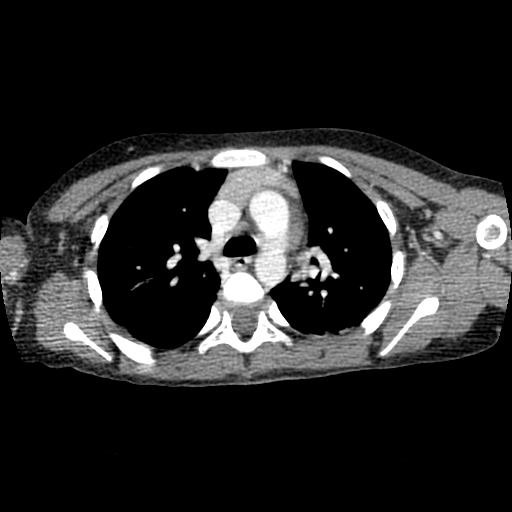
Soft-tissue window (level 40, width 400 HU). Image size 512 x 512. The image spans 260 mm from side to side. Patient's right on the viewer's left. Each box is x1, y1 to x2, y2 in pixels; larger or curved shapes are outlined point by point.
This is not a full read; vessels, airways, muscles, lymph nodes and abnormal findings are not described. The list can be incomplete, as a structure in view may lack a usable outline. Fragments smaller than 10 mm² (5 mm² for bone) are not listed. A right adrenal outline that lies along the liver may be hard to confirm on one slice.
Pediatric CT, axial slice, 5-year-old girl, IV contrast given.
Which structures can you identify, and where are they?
The right lung is at outline [177, 168, 189, 168, 194, 172, 222, 170, 225, 173, 207, 205, 208, 236, 198, 234, 192, 238, 197, 251, 195, 259, 211, 264, 219, 284, 213, 293, 215, 297, 209, 312, 196, 333, 178, 345, 160, 347, 137, 337, 131, 330, 131, 322, 119, 323, 112, 317, 102, 294, 98, 258, 110, 222, 125, 201, 145, 182] with a hole [174, 242, 182, 248, 182, 259, 168, 271, 165, 260, 172, 253] with a hole [176, 274, 180, 276, 178, 285, 170, 288, 167, 283] with a hole [150, 276, 154, 278, 148, 284, 127, 293, 128, 287]. Thymus: outline [262, 167, 275, 170, 289, 177, 295, 185, 298, 199, 291, 194, 272, 186, 265, 186, 256, 189, 244, 199, 242, 206, 228, 197, 218, 195, 218, 191, 223, 182, 233, 172, 242, 169]. Spinal canal: x1=232 y1=307 x2=254 y2=334. Esophagus at x1=232 y1=257 x2=251 y2=266. Left lung at outline [296, 162, 326, 166, 348, 179, 373, 205, 389, 240, 391, 263, 385, 291, 355, 321, 337, 330, 323, 329, 313, 333, 297, 329, 283, 315, 271, 293, 288, 281, 305, 288, 306, 294, 313, 296, 315, 285, 325, 286, 330, 280, 341, 277, 324, 249, 318, 243, 310, 242, 310, 217, 292, 166] with a hole [322, 287, 329, 292, 323, 307, 318, 293]. The skeleton is at outline [68, 322, 75, 324, 91, 341, 107, 353, 110, 359, 107, 359, 91, 346, 84, 343, 81, 340, 72, 340, 66, 337, 63, 332, 64, 326]; outline [88, 271, 92, 271, 95, 274, 101, 290, 101, 299, 98, 306, 98, 311, 94, 310, 95, 302, 89, 295, 88, 279, 85, 277, 85, 274]; x1=91 y1=216 x2=107 y2=247; outline [112, 334, 118, 335, 131, 342, 142, 345, 147, 348, 149, 353, 148, 355, 152, 360, 151, 364, 143, 367, 144, 365, 141, 362, 138, 362, 127, 356, 111, 337]; x1=132 y1=168 x2=158 y2=186; outline [224, 312, 227, 312, 230, 317, 232, 330, 237, 335, 238, 339, 245, 344, 252, 338, 257, 328, 259, 315, 262, 312, 267, 320, 288, 338, 289, 344, 282, 340, 263, 341, 253, 349, 240, 350, 228, 343, 218, 343, 208, 347, 201, 353, 199, 350, 200, 345, 220, 326]; x1=201 y1=306 x2=220 y2=333; x1=212 y1=150 x2=265 y2=166; x1=223 y1=272 x2=263 y2=302; x1=268 y1=302 x2=287 y2=325; x1=321 y1=157 x2=349 y2=175; outline [384, 302, 387, 302, 390, 305, 384, 318, 373, 331, 367, 333, 366, 328, 363, 324, 364, 319]; x1=377 y1=201 x2=396 y2=233; outline [427, 297, 434, 297, 437, 299, 438, 306, 435, 312, 432, 314, 422, 316, 415, 321, 402, 334, 394, 345, 386, 353, 382, 355, 381, 352, 399, 333, 412, 316, 418, 305]; x1=391 y1=252 x2=403 y2=287; x1=476 y1=214 x2=507 y2=249. The outer skin contour is at outline [286, 128, 347, 128, 375, 134, 460, 172, 487, 178, 499, 187, 510, 207, 510, 304, 497, 336, 487, 348, 449, 361, 351, 371, 310, 379, 211, 387, 127, 383, 42, 365, 22, 354, 1, 304, 1, 222, 24, 214, 67, 170, 99, 148, 123, 138, 152, 132, 202, 135].